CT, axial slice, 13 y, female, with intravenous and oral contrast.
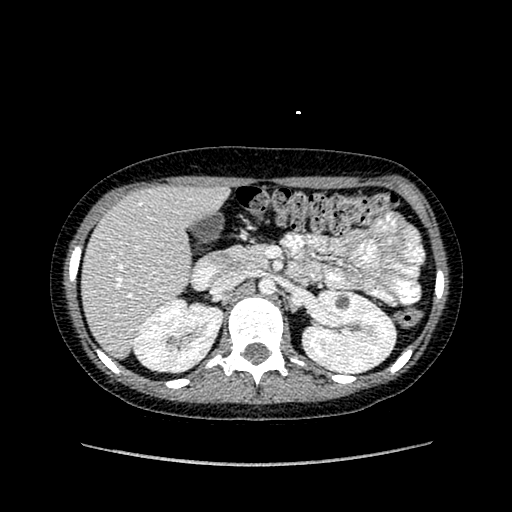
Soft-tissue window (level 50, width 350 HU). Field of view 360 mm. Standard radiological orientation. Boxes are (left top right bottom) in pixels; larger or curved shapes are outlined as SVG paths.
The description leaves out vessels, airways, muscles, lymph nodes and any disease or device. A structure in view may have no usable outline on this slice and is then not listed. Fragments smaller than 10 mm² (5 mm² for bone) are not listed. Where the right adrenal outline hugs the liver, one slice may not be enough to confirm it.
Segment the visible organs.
| Organ or tissue | Where |
|---|---|
| Liver | outline M174 185L226 186L229 191L217 208L202 211L185 225L190 256L185 285L149 311L136 328L128 352L118 358L100 345L85 316L81 282L86 249L99 221L125 196L145 188Z |
| Right kidney | outline M173 298H182L188 305L198 303L214 306L221 311L222 320L209 350L197 363L179 372L157 371L145 367L139 361L133 349V342L148 317L161 304Z |
| Gallbladder | outline M208 212H219L223 216V227L217 237L208 241H203L198 239L194 235L190 224L194 219Z |
| Duodenum | outline M226 250H229L231 252L230 262L228 266L213 279L206 289L199 290L194 288L191 284V275L197 261L204 255L211 252Z |
| Large intestine | (192 245 211 254); outline M243 184L261 186L268 191L285 187L293 191L303 190L326 195L355 196L391 192L398 198L399 205L382 210L365 226L353 225L337 234L328 231L314 232L307 223L304 229L298 230L281 227L270 216L258 218L242 207L234 196V188Z; outline M406 307H418L422 309L424 312L422 318L417 325L410 329L401 328L393 318V315L398 310Z |
| Pancreas | outline M253 244H264L266 246L263 251V255L268 260L266 265L259 268L235 265L233 263V257L235 252L244 246Z |
| Spinal canal | outline M253 343L262 344L267 348L268 355L264 360L260 362H251L244 357L243 352L245 348Z |
| Small intestine | outline M385 211L404 217L422 241L425 257L417 279L421 296L415 303L393 306L360 290L303 281L288 274V259L279 241L286 233L341 236L367 227Z |
| Left kidney | outline M324 290L358 294L377 305L391 319L395 327V343L379 364L361 372L341 373L326 369L307 354L302 345V334L306 328L324 320L317 305V297Z |
| Bones | outline M76 247H79L80 253L77 271L72 280L69 276V263L72 253Z; (97 351 119 373); (166 378 188 388); outline M249 297L266 299L279 310L283 325L279 350L284 362L283 367L287 372L285 375L278 369H270L265 371L256 382L252 374L247 371L233 369L227 375L218 363L211 367L206 365L218 355L226 358L231 353L233 344L229 329L230 313L235 305Z with a hole M255 341L265 344L271 350V355L258 365L252 364L240 355L248 343Z; (291 358 303 365); (332 374 355 384); outline M408 350L411 351L408 360L399 369L393 372L390 368Z; (435 271 444 297) |
| Skin surface | outline M211 146L317 148L368 154L403 165L429 187L444 208L457 237L463 285L451 335L437 358L414 383L392 397L346 415L277 421H218L174 417L139 409L103 389L83 369L60 334L50 298L52 254L66 218L95 184L121 168L169 152Z |